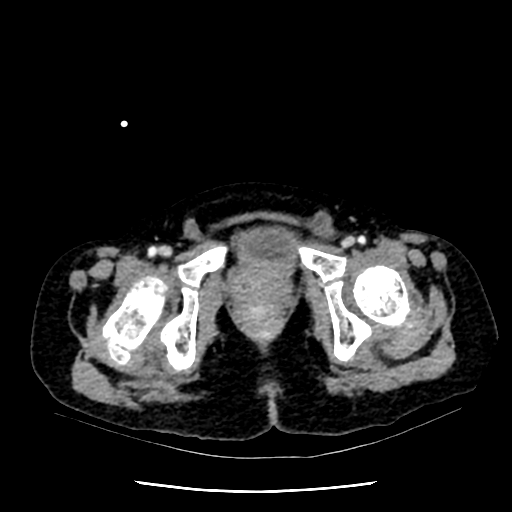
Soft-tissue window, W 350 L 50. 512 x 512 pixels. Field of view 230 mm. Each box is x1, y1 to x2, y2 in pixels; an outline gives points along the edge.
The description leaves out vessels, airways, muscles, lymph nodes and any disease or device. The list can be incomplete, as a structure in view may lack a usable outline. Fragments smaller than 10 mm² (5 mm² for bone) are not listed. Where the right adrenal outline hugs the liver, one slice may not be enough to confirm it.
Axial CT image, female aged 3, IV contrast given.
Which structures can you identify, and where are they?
Bladder: outline [258, 228, 273, 228, 293, 234, 296, 240, 295, 257, 290, 262, 281, 266, 254, 264, 242, 261, 236, 254, 234, 237, 246, 230]. The rectum is at outline [235, 265, 276, 268, 287, 285, 288, 298, 284, 309, 273, 315, 240, 315, 232, 302, 227, 283, 228, 270]. Upper right femur: outline [146, 279, 157, 280, 165, 286, 168, 294, 167, 302, 151, 331, 136, 348, 132, 357, 133, 363, 127, 367, 109, 357, 102, 337, 102, 330, 105, 322, 122, 303, 130, 287]. Upper left femur: outline [374, 264, 385, 264, 394, 268, 405, 284, 410, 309, 404, 322, 398, 326, 379, 323, 368, 318, 360, 310, 354, 299, 353, 285, 355, 279, 365, 268]. The remaining bones are at outline [183, 287, 187, 287, 197, 292, 198, 311, 195, 328, 195, 357, 190, 366, 184, 369, 176, 369, 168, 360, 167, 348, 161, 340, 160, 335, 165, 325, 178, 316, 183, 310]; outline [217, 249, 223, 250, 224, 255, 222, 264, 217, 269, 213, 271, 207, 271, 204, 273, 199, 280, 199, 284, 197, 287, 187, 284, 180, 278, 178, 273, 178, 269, 180, 266, 186, 264, 204, 252]; outline [303, 249, 314, 249, 334, 256, 345, 258, 345, 267, 342, 275, 324, 282, 316, 271, 310, 269, 303, 263, 300, 254, 300, 252]; outline [337, 281, 342, 282, 341, 299, 345, 308, 366, 323, 371, 330, 371, 333, 347, 360, 340, 360, 334, 354, 334, 330, 325, 290, 326, 286]. The body surface (skin) is at outline [241, 182, 298, 186, 358, 202, 404, 226, 437, 236, 459, 250, 480, 280, 495, 323, 493, 347, 475, 383, 456, 397, 382, 427, 333, 436, 276, 431, 243, 441, 209, 441, 131, 430, 86, 416, 59, 402, 36, 374, 30, 349, 38, 294, 54, 263, 72, 248, 116, 236, 142, 218, 188, 196].